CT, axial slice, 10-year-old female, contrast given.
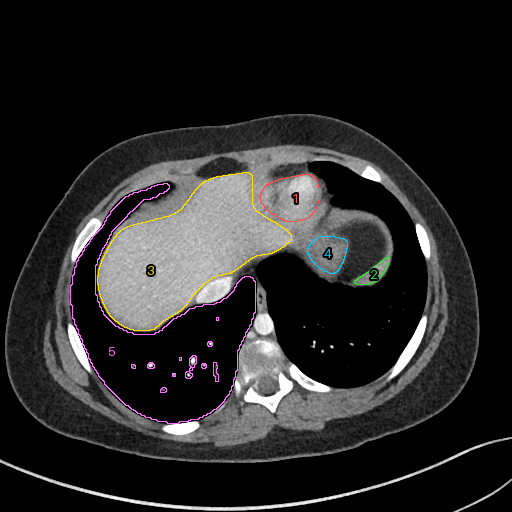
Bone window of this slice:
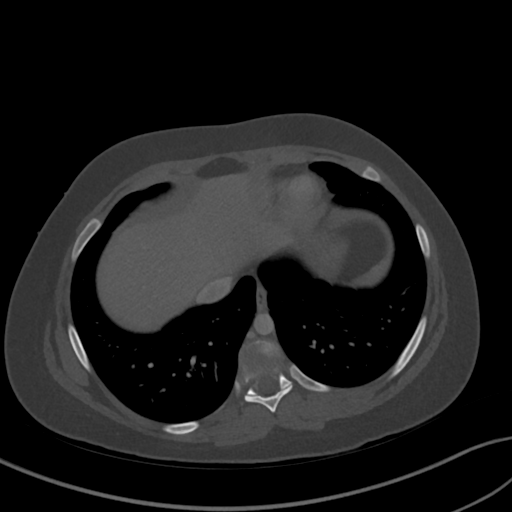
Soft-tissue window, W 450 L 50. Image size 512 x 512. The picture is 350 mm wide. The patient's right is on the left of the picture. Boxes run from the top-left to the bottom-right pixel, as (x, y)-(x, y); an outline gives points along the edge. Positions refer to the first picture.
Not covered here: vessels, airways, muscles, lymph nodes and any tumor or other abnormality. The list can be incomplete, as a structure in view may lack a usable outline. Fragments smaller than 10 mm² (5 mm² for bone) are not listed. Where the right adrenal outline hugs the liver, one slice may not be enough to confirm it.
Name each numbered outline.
1: heart
2: spleen
3: liver
4: stomach
5: right lung
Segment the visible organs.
- Right lung: outline (163, 183) (167, 183) (169, 188) (156, 197) (144, 199) (131, 211) (111, 232) (101, 251) (95, 266) (95, 293) (103, 313) (128, 332) (153, 334) (189, 308) (219, 302) (242, 277) (250, 276) (255, 281) (255, 312) (237, 351) (237, 370) (229, 394) (210, 413) (178, 423) (157, 421) (137, 413) (104, 384) (82, 344) (70, 304) (70, 285) (76, 261) (110, 211) (125, 196) with a hole (193, 355) (196, 362) (192, 367) (189, 359)
- Liver: outline (242, 172) (252, 175) (255, 209) (285, 228) (291, 234) (289, 242) (272, 253) (251, 258) (230, 273) (213, 277) (180, 311) (154, 329) (133, 330) (115, 321) (104, 307) (97, 276) (101, 260) (116, 234) (127, 226) (173, 214) (205, 180)
- Esophagus: (257, 286)-(265, 311)
- Spinal canal: (258, 375)-(277, 393)
- Left lung: outline (313, 162) (332, 162) (380, 184) (407, 213) (425, 263) (425, 300) (411, 336) (390, 367) (378, 377) (352, 387) (336, 387) (313, 379) (285, 353) (270, 314) (268, 292) (258, 276) (259, 266) (265, 260) (285, 256) (298, 261) (314, 278) (331, 286) (336, 284) (357, 290) (377, 286) (392, 267) (396, 248) (389, 225) (369, 209) (335, 203) (326, 181) (310, 168)
- Heart: (260, 174)-(319, 221)
- Stomach: (307, 236)-(347, 273)
- Spleen: outline (388, 256) (388, 265) (385, 271) (376, 281) (368, 284) (354, 283) (354, 280)
- Bones: outline (70, 325) (74, 328) (85, 352) (87, 362) (89, 365) (89, 370) (86, 369) (80, 362) (70, 343) (68, 335) (68, 327); outline (93, 218) (97, 219) (100, 222) (100, 225) (73, 260) (72, 250) (74, 244) (80, 233); (164, 422)-(198, 434); (235, 381)-(240, 391); outline (280, 373) (292, 383) (292, 387) (287, 393) (281, 397) (276, 406) (275, 411) (270, 411) (261, 403) (249, 402) (244, 399) (244, 396) (250, 388) (258, 395) (263, 397) (274, 395) (280, 390) (278, 379); (244, 374)-(253, 381); (256, 340)-(277, 355); outline (292, 365) (295, 366) (311, 380) (322, 384) (328, 387) (329, 389) (327, 391) (315, 391) (304, 387) (290, 374) (289, 369); (362, 166)-(380, 181); outline (423, 317) (425, 317) (426, 319) (425, 328) (415, 351) (403, 368) (395, 375) (390, 377) (395, 365) (412, 338); outline (417, 224) (419, 224) (424, 229) (427, 235) (430, 248) (430, 253) (428, 257) (424, 254) (418, 239) (416, 232)
- Skin surface: outline (280, 114) (327, 116) (367, 132) (416, 173) (448, 214) (469, 258) (479, 313) (477, 353) (460, 392) (428, 419) (352, 449) (328, 455) (255, 463) (152, 459) (74, 439) (37, 420) (12, 387) (2, 339) (10, 300) (22, 267) (44, 224) (78, 175) (101, 153) (135, 136) (175, 128) (234, 124)